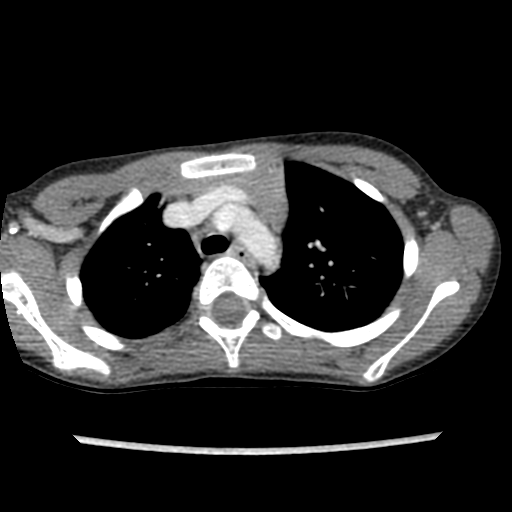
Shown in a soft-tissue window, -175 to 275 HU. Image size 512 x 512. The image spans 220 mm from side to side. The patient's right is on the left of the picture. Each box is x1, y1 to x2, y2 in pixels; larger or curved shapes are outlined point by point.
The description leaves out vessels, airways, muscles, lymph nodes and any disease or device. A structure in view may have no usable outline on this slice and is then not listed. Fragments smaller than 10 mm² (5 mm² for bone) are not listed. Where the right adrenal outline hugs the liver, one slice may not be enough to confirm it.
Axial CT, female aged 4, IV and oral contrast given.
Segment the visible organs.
Spinal canal: x1=211 y1=292 x2=245 y2=325
Right lung: outline [150, 199, 155, 202, 159, 220, 166, 229, 180, 230, 188, 236, 198, 260, 197, 278, 188, 291, 187, 305, 177, 319, 142, 336, 125, 336, 107, 328, 88, 305, 82, 270, 91, 251, 108, 229]
Left lung: outline [292, 163, 312, 166, 351, 184, 380, 204, 399, 232, 402, 259, 398, 285, 380, 312, 365, 323, 336, 330, 307, 325, 280, 310, 262, 283, 263, 278, 282, 267, 284, 235, 291, 215, 286, 176]
Thymus: outline [265, 166, 275, 166, 281, 172, 283, 179, 287, 214, 285, 224, 280, 228, 275, 228, 271, 224, 262, 207, 248, 191, 235, 185, 217, 185, 201, 194, 167, 194, 163, 190, 164, 182, 171, 177, 200, 179]
Esophagus: x1=229 y1=246 x2=256 y2=268
Skeleton: outline [12, 271, 19, 275, 31, 291, 40, 315, 51, 331, 76, 349, 100, 359, 108, 367, 109, 372, 107, 374, 92, 368, 76, 367, 64, 369, 54, 364, 52, 351, 43, 336, 20, 313, 17, 313, 17, 307, 4, 297, 3, 274]; x1=66 y1=276 x2=81 y2=306; x1=83 y1=326 x2=122 y2=349; outline [134, 188, 138, 190, 141, 194, 142, 201, 136, 206, 120, 214, 110, 222, 104, 230, 99, 233, 98, 229, 102, 223, 112, 213, 117, 204, 125, 200]; x1=181 y1=153 x2=255 y2=181; x1=199 y1=256 x2=258 y2=305; outline [250, 310, 255, 310, 258, 313, 259, 317, 240, 344, 237, 351, 237, 365, 235, 367, 232, 367, 229, 364, 226, 352, 223, 347, 199, 324, 200, 318, 202, 316, 206, 316, 220, 328, 236, 329, 242, 325, 244, 318]; outline [264, 297, 277, 310, 289, 318, 304, 326, 324, 333, 338, 333, 360, 328, 377, 321, 394, 310, 399, 310, 399, 313, 395, 320, 375, 337, 357, 345, 343, 347, 334, 345, 323, 338, 314, 335, 304, 337, 290, 333, 263, 307, 262, 303]; x1=263 y1=325 x2=280 y2=339; x1=354 y1=178 x2=383 y2=200; outline [447, 281, 457, 282, 459, 285, 458, 289, 454, 293, 441, 299, 431, 309, 424, 322, 389, 359, 383, 372, 378, 377, 372, 380, 367, 379, 364, 376, 364, 374, 370, 366, 396, 346, 414, 328, 425, 313, 435, 289, 441, 283]; x1=404 y1=239 x2=418 y2=276
Outer skin contour: outline [318, 131, 364, 134, 393, 144, 412, 157, 442, 187, 476, 203, 492, 220, 500, 244, 499, 270, 493, 292, 474, 325, 444, 354, 411, 373, 370, 389, 321, 383, 210, 379, 151, 385, 117, 393, 95, 393, 72, 387, 37, 370, 25, 360, 1, 306, 0, 283, 1, 209, 18, 190, 54, 168, 89, 158]